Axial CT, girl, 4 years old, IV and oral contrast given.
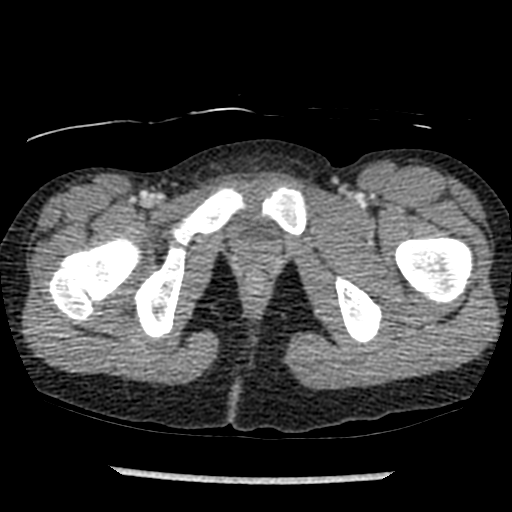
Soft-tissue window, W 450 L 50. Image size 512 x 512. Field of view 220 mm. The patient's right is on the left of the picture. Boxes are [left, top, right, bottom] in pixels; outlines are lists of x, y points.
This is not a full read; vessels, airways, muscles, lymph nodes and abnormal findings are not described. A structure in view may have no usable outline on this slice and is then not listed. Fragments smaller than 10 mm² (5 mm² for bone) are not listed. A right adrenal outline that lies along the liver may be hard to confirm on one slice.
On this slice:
Right proximal femur: outline 116,239 127,240 138,248 139,259 133,271 115,292 93,304 90,315 80,319 68,316 58,306 50,290 49,283 53,271 73,252 94,248
Urinary bladder: [228, 216, 278, 260]
Left proximal femur: outline 432,238 453,238 467,248 470,257 470,272 465,286 456,297 446,302 433,301 412,286 398,267 395,258 396,249 405,240
Other bones: outline 171,246 181,248 185,252 180,292 173,312 174,318 171,329 159,337 153,337 147,334 141,325 135,295 146,279 162,267; outline 224,188 232,189 239,194 243,206 235,210 218,229 206,234 197,231 191,235 185,245 177,241 174,231 179,228 185,219 208,198; [262, 187, 305, 235]; [336, 278, 381, 342]
Skin surface: outline 254,139 291,142 336,162 348,162 387,149 432,150 464,163 491,187 510,212 511,272 507,299 510,304 488,361 467,395 436,409 309,432 286,433 178,429 125,421 60,401 36,384 23,361 1,303 1,232 25,202 44,184 71,171 91,167 157,170 208,148